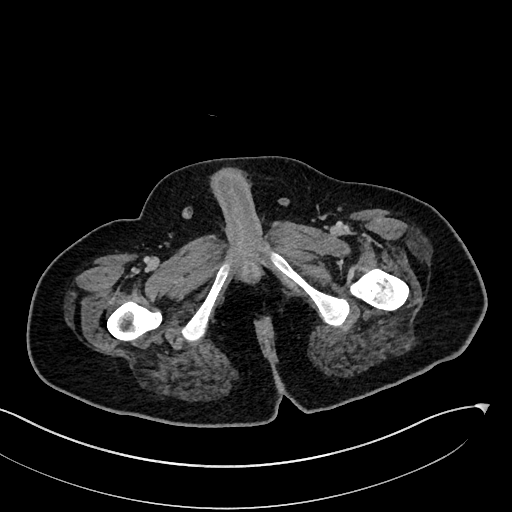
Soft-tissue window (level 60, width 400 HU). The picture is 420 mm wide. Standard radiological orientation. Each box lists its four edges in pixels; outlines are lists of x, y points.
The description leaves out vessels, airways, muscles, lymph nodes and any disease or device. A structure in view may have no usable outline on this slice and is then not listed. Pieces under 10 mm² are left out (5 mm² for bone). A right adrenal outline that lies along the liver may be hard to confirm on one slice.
Axial CT image, boy aged 15, with contrast.
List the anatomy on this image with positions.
Right proximal femur: left=106, top=302, right=161, bottom=340. Left proximal femur: left=350, top=268, right=409, bottom=310. Other bones: outline (222, 267) (227, 274) (211, 307) (209, 315) (207, 317) (207, 321) (203, 328) (203, 332) (196, 339) (190, 340) (184, 336) (182, 330) (205, 301) (216, 279) (216, 276) (220, 268); outline (273, 254) (277, 254) (283, 258) (287, 264) (314, 289) (323, 294) (345, 300) (349, 306) (349, 311) (345, 319) (339, 325) (328, 323) (309, 294) (299, 284) (276, 266) (273, 261). Skin surface: outline (247, 156) (291, 158) (338, 180) (391, 188) (434, 208) (467, 248) (485, 288) (485, 313) (465, 349) (416, 377) (332, 409) (308, 412) (284, 401) (270, 421) (247, 427) (188, 427) (120, 415) (85, 403) (44, 382) (30, 361) (26, 328) (34, 290) (50, 263) (92, 230) (137, 215) (154, 187) (168, 174) (206, 160).